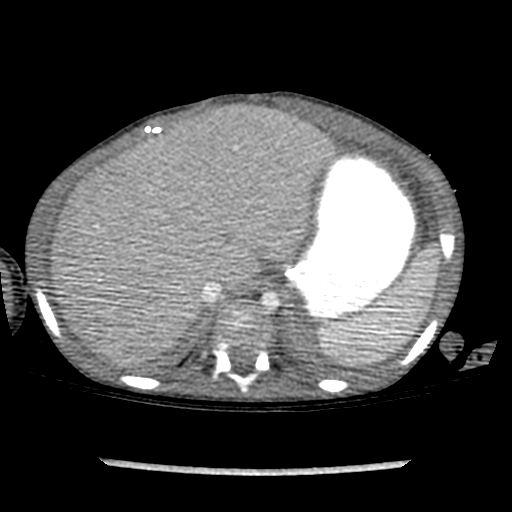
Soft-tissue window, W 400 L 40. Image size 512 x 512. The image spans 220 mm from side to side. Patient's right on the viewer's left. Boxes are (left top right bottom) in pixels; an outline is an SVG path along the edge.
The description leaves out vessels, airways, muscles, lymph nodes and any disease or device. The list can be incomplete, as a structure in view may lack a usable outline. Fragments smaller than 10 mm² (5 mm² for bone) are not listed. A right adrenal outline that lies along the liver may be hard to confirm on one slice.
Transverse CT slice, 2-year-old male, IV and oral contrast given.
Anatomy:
Spinal canal at (230 343 256 374). The liver is at outline M236 102L269 106L308 120L331 136L339 148L327 161L315 183L301 248L284 263L265 261L259 277L250 283L229 286L216 279L207 281L200 293V313L176 344L142 366L109 365L78 340L58 309L49 267L58 214L76 181L90 169L158 135L191 114Z. Spleen: outline M430 240H436L441 247L437 286L429 312L409 343L395 357L375 366L350 368L330 362L318 345L317 326L328 320L345 321L369 307L396 280L421 246Z. Stomach: outline M348 152L370 154L400 178L417 210V243L407 264L368 305L345 318L314 320L296 299L283 277V270L304 246L320 176L335 156Z. The skeleton is at (37 291 59 335); (122 376 158 388); (215 344 230 373); (229 374 254 390); (256 352 268 370); (320 380 346 391); outline M434 321L436 322L435 329L432 337L426 346L413 359L403 364L402 362L406 358L417 340L425 331L426 328Z; (440 234 453 257). The outer skin contour is at outline M242 92H295L358 112L424 152L439 167L453 190L465 240L463 269L453 308L427 355L400 381L378 395L359 400H171L159 393L121 389L81 377L44 330L30 300L19 328L12 330L4 298L0 256L1 252H6L24 268V237L28 223L48 185L95 144L149 114L214 96Z.